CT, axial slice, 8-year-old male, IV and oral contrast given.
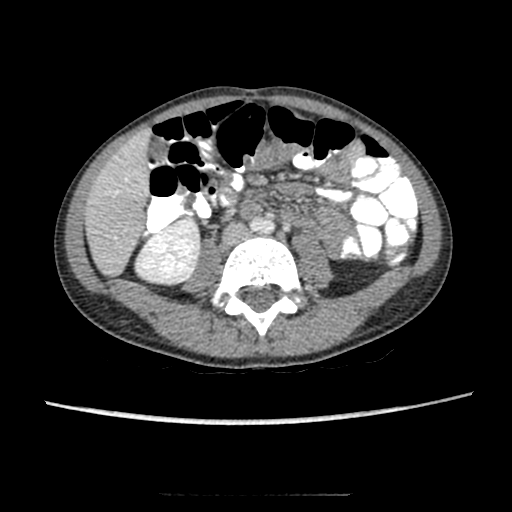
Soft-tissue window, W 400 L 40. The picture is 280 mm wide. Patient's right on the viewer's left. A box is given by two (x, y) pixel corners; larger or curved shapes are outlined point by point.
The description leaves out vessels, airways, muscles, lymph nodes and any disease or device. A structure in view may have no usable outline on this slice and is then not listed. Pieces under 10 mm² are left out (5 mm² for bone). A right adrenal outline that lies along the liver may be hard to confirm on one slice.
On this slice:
[{"structure": "liver", "location": ["outline (146, 129) (148, 199) (145, 226) (121, 271) (107, 276) (98, 268) (90, 250) (85, 228) (87, 199) (96, 178) (111, 157)"], "area": "about 19.3 cm² on this slice"},
{"structure": "right kidney", "location": ["outline (185, 217) (192, 219) (197, 224) (199, 231) (198, 257) (190, 276) (182, 283) (175, 285) (143, 279) (135, 269) (135, 262) (142, 247) (158, 231)"], "area": "about 9.7 cm² on this slice"},
{"structure": "large intestine", "location": ["outline (235, 100) (280, 103) (338, 120) (352, 126) (355, 132) (344, 147) (312, 164) (306, 171) (243, 188) (235, 195) (226, 215) (205, 220) (183, 215) (144, 238) (151, 199) (151, 170) (167, 154) (166, 142) (156, 126) (176, 116)", "(382, 217)-(418, 265)"], "area": "about 51.8 cm² on this slice"},
{"structure": "gallbladder", "location": ["(148, 134)-(165, 161)"], "area": "about 1.2 cm² on this slice"},
{"structure": "small intestine", "location": ["outline (361, 132) (379, 140) (393, 152) (407, 175) (418, 207) (417, 216) (412, 219) (391, 215) (384, 221) (379, 259) (371, 262) (332, 259) (312, 229) (296, 224) (298, 216) (329, 205) (318, 195) (268, 198) (263, 212) (246, 221) (242, 218) (240, 201) (247, 190) (286, 182) (308, 186) (326, 182) (328, 178) (325, 175) (313, 170) (345, 149)"], "area": "about 32.4 cm² on this slice"},
{"structure": "skeleton", "location": ["outline (265, 238) (279, 242) (288, 250) (295, 264) (299, 286) (284, 289) (271, 282) (262, 285) (247, 284) (240, 286) (232, 295) (228, 291) (222, 291) (218, 295) (217, 301) (214, 302) (223, 269) (233, 250) (248, 239) (260, 240)", "outline (232, 297) (235, 297) (245, 303) (256, 313) (261, 313) (268, 310) (274, 303) (284, 297) (291, 300) (297, 307) (295, 311) (292, 313) (287, 313) (280, 310) (275, 315) (265, 332) (263, 334) (260, 334) (256, 327) (242, 312) (237, 314) (229, 314) (226, 312) (225, 307)"]},
{"structure": "outer skin contour", "location": ["outline (277, 86) (311, 90) (349, 106) (397, 138) (426, 169) (445, 203) (452, 238) (449, 268) (433, 300) (401, 327) (365, 345) (322, 361) (269, 369) (222, 369) (193, 364) (132, 345) (93, 324) (65, 292) (54, 254) (60, 206) (83, 164) (119, 129) (179, 96) (204, 88)"]}]